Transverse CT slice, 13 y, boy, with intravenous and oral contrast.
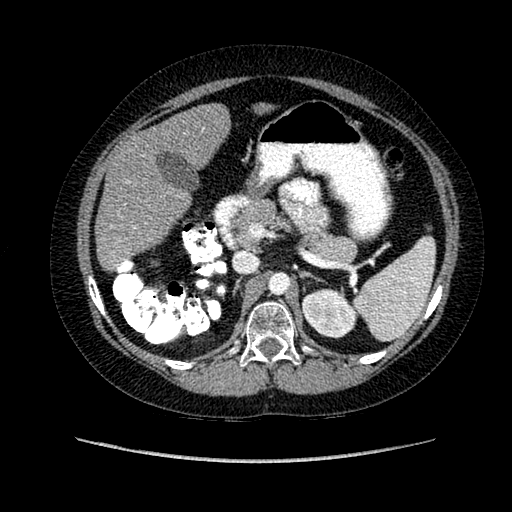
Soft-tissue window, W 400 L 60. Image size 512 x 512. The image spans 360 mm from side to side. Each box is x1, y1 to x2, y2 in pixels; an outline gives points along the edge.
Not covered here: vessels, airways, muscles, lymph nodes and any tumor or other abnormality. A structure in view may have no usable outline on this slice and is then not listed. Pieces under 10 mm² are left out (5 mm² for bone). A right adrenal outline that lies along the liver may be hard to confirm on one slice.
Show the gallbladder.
Outline [161, 149, 171, 149, 178, 152, 195, 170, 199, 177, 199, 187, 196, 190, 189, 190, 170, 183, 161, 176, 156, 167, 155, 161, 156, 153].
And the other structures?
- Liver: outline [214, 102, 227, 107, 231, 124, 204, 167, 195, 167, 172, 147, 160, 147, 154, 154, 158, 175, 166, 183, 189, 192, 192, 197, 190, 206, 160, 243, 133, 255, 114, 270, 103, 269, 96, 253, 95, 222, 112, 156, 132, 135, 180, 112]; outline [259, 102, 273, 103, 276, 104, 277, 107, 270, 111, 257, 115, 252, 112, 252, 106]
- Large intestine: outline [197, 209, 212, 218, 222, 258, 227, 265, 226, 297, 220, 305, 221, 313, 199, 334, 166, 342, 149, 341, 126, 321, 122, 304, 112, 292, 113, 279, 129, 263, 141, 266, 153, 263, 167, 276, 193, 286, 195, 275, 182, 245, 180, 223, 183, 216]; outline [390, 144, 403, 148, 406, 155, 405, 170, 402, 176, 397, 181, 395, 181, 389, 173, 383, 158, 384, 149]
- Duodenum: outline [230, 194, 244, 194, 247, 196, 249, 200, 248, 204, 237, 211, 229, 221, 231, 231, 237, 244, 236, 249, 230, 248, 222, 240, 220, 236, 220, 231, 213, 215, 213, 209, 217, 202, 221, 198]
- Pancreas: outline [259, 198, 270, 199, 275, 202, 278, 211, 287, 222, 289, 229, 287, 230, 280, 225, 275, 228, 268, 228, 257, 221, 252, 222, 247, 227, 247, 233, 252, 238, 259, 241, 259, 246, 262, 250, 262, 253, 254, 253, 245, 249, 240, 249, 240, 245, 234, 233, 231, 221, 238, 212, 248, 206, 252, 201]; outline [314, 233, 326, 233, 334, 236, 342, 236, 346, 239, 339, 248, 338, 262, 324, 259, 310, 252, 303, 245, 302, 238, 308, 234]
- Right adrenal gland: x1=232 y1=279 x2=243 y2=302
- Stomach: outline [314, 98, 325, 100, 346, 114, 381, 158, 391, 190, 393, 211, 385, 228, 371, 240, 358, 241, 350, 235, 345, 222, 345, 207, 333, 198, 326, 178, 304, 171, 297, 157, 288, 175, 263, 194, 253, 195, 247, 188, 262, 128, 292, 106]
- Spinal canal: outline [266, 338, 278, 339, 282, 345, 281, 350, 272, 357, 266, 356, 261, 352, 258, 347, 258, 344]
- Small intestine: outline [301, 174, 310, 179, 318, 180, 321, 183, 323, 201, 330, 212, 330, 223, 326, 230, 301, 232, 279, 203, 279, 185]
- Left adrenal gland: outline [299, 267, 304, 268, 309, 272, 324, 279, 326, 282, 318, 282, 308, 278, 304, 278, 301, 280, 297, 272, 297, 269]
- Left kidney: outline [323, 288, 328, 288, 339, 293, 351, 305, 355, 313, 356, 319, 353, 327, 339, 337, 330, 337, 319, 333, 307, 321, 302, 311, 302, 301, 304, 297, 312, 291]
- Spleen: outline [427, 234, 435, 239, 436, 253, 425, 304, 403, 334, 387, 342, 380, 341, 373, 336, 357, 312, 353, 299, 372, 276]
- Bones: outline [90, 278, 94, 281, 97, 288, 103, 305, 103, 313, 94, 303, 90, 295, 89, 289, 86, 286, 86, 282]; x1=166 y1=360 x2=191 y2=370; outline [267, 302, 274, 302, 283, 306, 289, 314, 293, 325, 293, 347, 297, 355, 302, 357, 301, 363, 295, 363, 291, 359, 286, 358, 274, 360, 273, 357, 283, 346, 275, 336, 266, 335, 256, 345, 265, 357, 265, 360, 252, 359, 247, 364, 241, 365, 240, 360, 248, 344, 246, 328, 250, 316, 257, 306]; x1=303 y1=346 x2=309 y2=350; x1=360 y1=351 x2=385 y2=363; outline [439, 286, 441, 287, 440, 299, 431, 313, 427, 317, 425, 317, 424, 316, 426, 313, 427, 306]
- Skin surface: outline [239, 44, 320, 48, 348, 56, 381, 72, 425, 111, 461, 158, 475, 188, 481, 210, 484, 249, 481, 285, 471, 315, 452, 348, 426, 377, 380, 405, 337, 417, 264, 415, 235, 421, 195, 419, 166, 411, 142, 403, 108, 382, 82, 355, 58, 313, 50, 281, 50, 236, 60, 188, 77, 155, 121, 100, 146, 78, 189, 56]